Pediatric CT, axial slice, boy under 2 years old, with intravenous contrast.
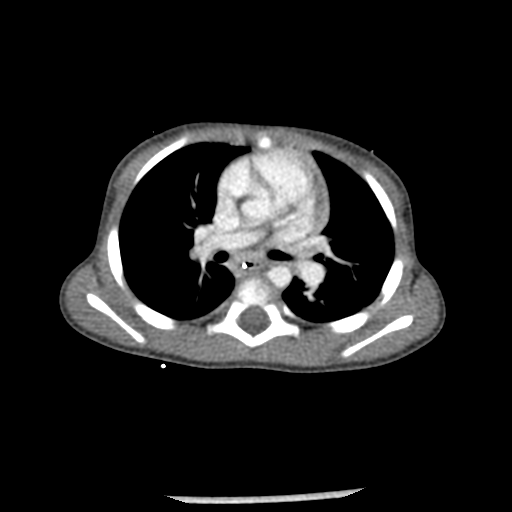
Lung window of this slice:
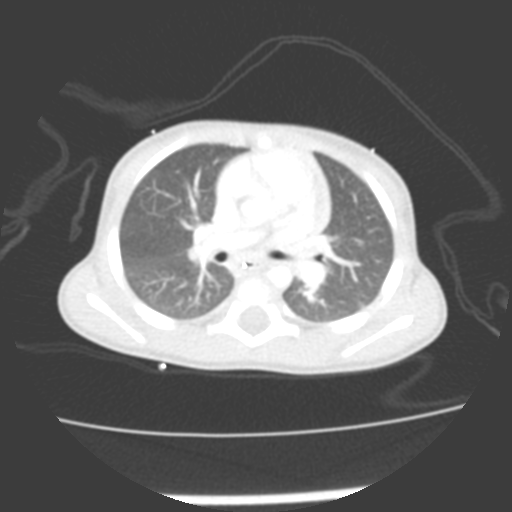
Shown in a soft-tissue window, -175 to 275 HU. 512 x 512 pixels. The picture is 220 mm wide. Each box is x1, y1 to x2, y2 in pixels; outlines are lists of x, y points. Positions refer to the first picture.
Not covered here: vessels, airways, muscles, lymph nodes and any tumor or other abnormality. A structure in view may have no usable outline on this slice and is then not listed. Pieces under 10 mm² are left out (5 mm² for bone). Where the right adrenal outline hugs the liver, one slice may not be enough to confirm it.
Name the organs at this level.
Spinal canal, right lung, left lung, heart and esophagus.
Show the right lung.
Outline [206, 143, 231, 146, 239, 153, 218, 174, 210, 217, 195, 218, 187, 256, 201, 275, 211, 264, 223, 267, 232, 278, 232, 286, 229, 293, 208, 311, 190, 317, 175, 317, 146, 303, 131, 287, 122, 262, 120, 226, 131, 195, 155, 166, 183, 148].
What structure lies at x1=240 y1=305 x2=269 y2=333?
Spinal canal.
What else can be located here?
- Left lung: outline [319, 154, 341, 162, 368, 186, 393, 238, 391, 264, 374, 298, 349, 315, 323, 321, 302, 317, 283, 297, 284, 291, 294, 281, 299, 282, 302, 292, 311, 297, 326, 278, 330, 261, 334, 258, 330, 241, 324, 233, 330, 218, 331, 201, 317, 160]
- Heart: outline [266, 149, 299, 154, 318, 169, 327, 193, 325, 223, 308, 244, 296, 249, 272, 246, 230, 249, 218, 239, 213, 228, 220, 178, 239, 157]
- Esophagus: x1=231 y1=254 x2=264 y2=276
- Bones: outline [89, 293, 97, 296, 122, 321, 137, 332, 143, 338, 143, 341, 140, 342, 136, 340, 110, 316, 92, 306, 87, 300, 87, 295]; x1=107 y1=229 x2=122 y2=285; x1=135 y1=304 x2=173 y2=329; outline [182, 138, 185, 138, 185, 142, 181, 146, 159, 160, 136, 180, 136, 177, 140, 170, 153, 156]; outline [252, 280, 255, 282, 258, 281, 256, 288, 260, 288, 265, 292, 264, 304, 274, 305, 280, 317, 287, 324, 297, 328, 297, 334, 277, 335, 263, 343, 250, 346, 228, 333, 209, 331, 210, 327, 224, 320, 231, 305, 235, 301, 242, 301, 238, 294, 242, 287] with a hole [251, 303, 260, 304, 271, 320, 270, 325, 254, 337, 242, 330, 235, 322, 239, 313]; x1=259 y1=136 x2=273 y2=147; x1=284 y1=307 x2=289 y2=313; x1=331 y1=313 x2=367 y2=332; outline [405, 315, 410, 315, 412, 317, 410, 324, 406, 327, 388, 332, 362, 346, 349, 355, 343, 355, 344, 351, 349, 347, 367, 339, 399, 317]; outline [366, 174, 369, 174, 379, 184, 386, 194, 393, 208, 395, 226, 392, 224, 387, 216, 380, 201, 366, 179]; x1=381 y1=260 x2=402 y2=304
- Skin surface: outline [188, 124, 275, 124, 307, 128, 352, 142, 382, 160, 405, 189, 417, 254, 443, 300, 443, 319, 437, 332, 408, 355, 382, 365, 349, 371, 294, 373, 270, 369, 210, 369, 152, 359, 113, 349, 75, 329, 62, 310, 60, 296, 66, 279, 94, 243, 114, 171, 139, 144]